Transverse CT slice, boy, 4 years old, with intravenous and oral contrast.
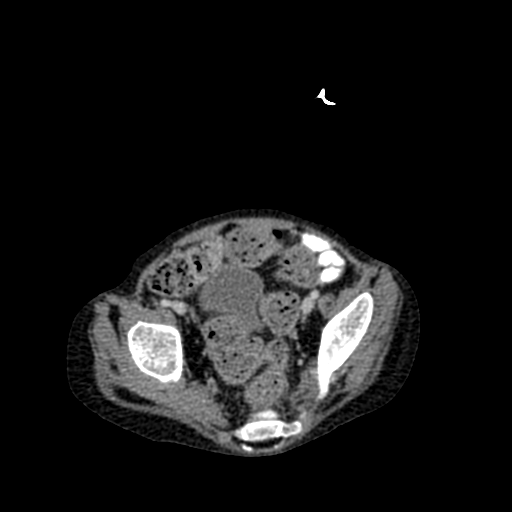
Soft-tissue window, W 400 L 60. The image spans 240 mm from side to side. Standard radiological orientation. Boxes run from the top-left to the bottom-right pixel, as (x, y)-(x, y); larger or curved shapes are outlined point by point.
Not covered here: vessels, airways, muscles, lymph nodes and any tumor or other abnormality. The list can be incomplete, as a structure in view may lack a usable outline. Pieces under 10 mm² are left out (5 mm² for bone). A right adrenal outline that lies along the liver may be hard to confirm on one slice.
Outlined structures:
Large bowel at outline (242, 226) (281, 230) (285, 234) (285, 248) (302, 243) (314, 255) (313, 265) (318, 270) (316, 285) (303, 288) (291, 281) (277, 282) (272, 274) (282, 266) (274, 255) (254, 268) (222, 262) (195, 291) (184, 297) (164, 297) (149, 289) (148, 275) (171, 252) (183, 251); outline (227, 315) (237, 316) (247, 327) (250, 336) (258, 335) (263, 340) (258, 369) (250, 378) (235, 385) (228, 385) (221, 379) (214, 363) (208, 357) (207, 345) (201, 333) (202, 326) (210, 318); (258, 290)-(299, 335). The bladder is at outline (221, 264) (233, 264) (242, 269) (253, 271) (261, 278) (263, 289) (256, 303) (259, 318) (264, 325) (262, 329) (250, 331) (247, 324) (234, 313) (208, 312) (199, 308) (197, 297) (200, 289). Rectum at outline (277, 338) (284, 339) (290, 353) (290, 357) (284, 369) (288, 382) (287, 395) (281, 403) (250, 411) (249, 404) (243, 397) (242, 392) (246, 384) (253, 378) (259, 376) (268, 365) (269, 362) (263, 357) (263, 350) (267, 343). Small bowel: outline (291, 228) (295, 228) (300, 232) (310, 234) (327, 242) (330, 247) (345, 260) (346, 268) (344, 275) (336, 281) (330, 283) (322, 283) (319, 278) (321, 270) (317, 265) (318, 258) (316, 253) (299, 239) (295, 241) (288, 241) (288, 230). Bone: outline (139, 321) (167, 325) (177, 330) (181, 344) (182, 365) (179, 378) (176, 381) (163, 382) (142, 371) (134, 361) (128, 345) (128, 332); (238, 419)-(300, 439); (242, 444)-(253, 452); outline (365, 292) (372, 299) (369, 323) (352, 352) (331, 373) (327, 390) (321, 396) (317, 369) (322, 332) (335, 315). Body surface (skin): outline (245, 208) (280, 210) (324, 224) (403, 276) (417, 301) (419, 339) (411, 369) (400, 389) (379, 408) (303, 445) (273, 455) (252, 457) (148, 439) (91, 411) (72, 391) (66, 369) (68, 335) (81, 308) (115, 285) (145, 251) (175, 230) (207, 216).